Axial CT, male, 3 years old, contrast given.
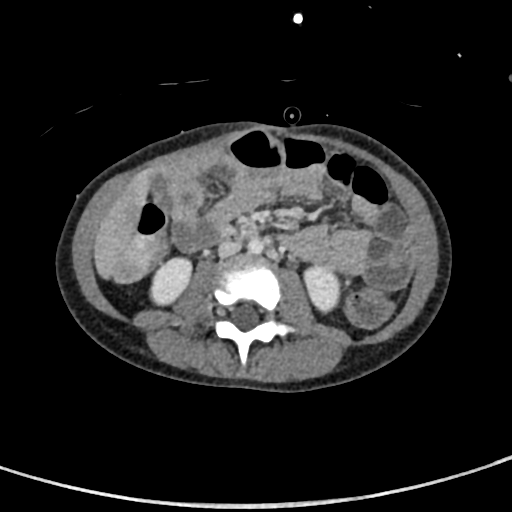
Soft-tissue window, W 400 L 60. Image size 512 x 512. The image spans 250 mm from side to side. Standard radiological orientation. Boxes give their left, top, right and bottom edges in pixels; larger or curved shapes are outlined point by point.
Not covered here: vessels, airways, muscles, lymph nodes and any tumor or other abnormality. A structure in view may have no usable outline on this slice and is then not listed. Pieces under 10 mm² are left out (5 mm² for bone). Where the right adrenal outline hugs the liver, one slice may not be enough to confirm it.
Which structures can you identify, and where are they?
| Structure | Location |
|---|---|
| Liver | outline (147, 169) (151, 169) (147, 194) (138, 209) (129, 241) (111, 274) (104, 277) (100, 274) (94, 260) (97, 232) (125, 187) (139, 172) |
| Large intestine | outline (148, 201) (160, 207) (167, 216) (166, 232) (169, 240) (169, 250) (162, 261) (138, 281) (132, 283) (113, 281) (112, 275) (129, 245) (140, 208) (142, 204); outline (252, 128) (265, 130) (279, 139) (283, 136) (293, 136) (319, 141) (326, 149) (326, 159) (323, 163) (302, 169) (257, 169) (242, 165) (230, 156) (227, 146); outline (409, 247) (414, 253) (412, 272) (407, 286) (389, 296) (396, 305) (387, 320) (374, 328) (361, 328) (351, 323) (344, 313) (343, 304) (350, 294) (366, 285) (364, 268) (367, 265) (376, 266) (387, 262) |
| Small intestine | outline (214, 143) (224, 144) (236, 163) (260, 171) (304, 170) (325, 163) (334, 151) (346, 152) (383, 175) (394, 198) (408, 216) (415, 238) (389, 259) (365, 264) (362, 274) (356, 277) (345, 277) (327, 265) (301, 259) (278, 239) (279, 233) (290, 234) (322, 223) (328, 225) (330, 234) (340, 228) (365, 225) (345, 201) (328, 192) (317, 201) (300, 196) (279, 196) (260, 203) (225, 224) (211, 245) (184, 253) (170, 239) (168, 214) (149, 196) (150, 178) (160, 162) |
| Right kidney | outline (176, 257) (185, 258) (191, 263) (191, 274) (189, 281) (183, 292) (174, 300) (168, 303) (160, 304) (152, 299) (151, 285) (153, 277) (164, 264) |
| Duodenum | left=227, top=233, right=241, bottom=240 |
| Left kidney | outline (316, 266) (330, 270) (339, 283) (339, 301) (337, 305) (331, 310) (321, 310) (318, 308) (313, 302) (306, 287) (306, 272) (308, 269) |
| Bones | outline (260, 267) (270, 271) (277, 281) (279, 298) (273, 308) (269, 309) (253, 299) (242, 297) (228, 304) (223, 304) (218, 300) (216, 292) (225, 289) (227, 276) (229, 274); outline (219, 322) (229, 322) (242, 332) (247, 332) (261, 324) (272, 322) (277, 325) (284, 326) (286, 328) (286, 331) (283, 334) (275, 334) (267, 341) (259, 339) (253, 340) (249, 344) (247, 354) (245, 359) (243, 360) (240, 356) (236, 342) (231, 338) (221, 337) (217, 333) (216, 325) |
| Skin surface | outline (220, 122) (256, 122) (279, 127) (333, 124) (350, 128) (392, 150) (429, 187) (443, 213) (451, 241) (449, 283) (429, 326) (398, 357) (351, 381) (310, 391) (284, 393) (216, 387) (179, 381) (141, 369) (107, 351) (78, 324) (62, 296) (56, 276) (58, 241) (78, 195) (93, 178) (121, 158) (174, 134) |